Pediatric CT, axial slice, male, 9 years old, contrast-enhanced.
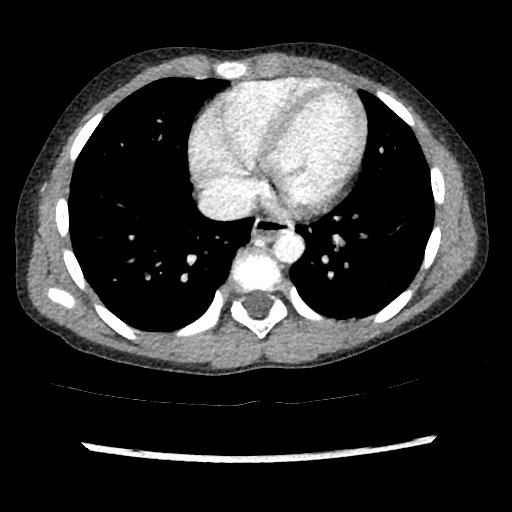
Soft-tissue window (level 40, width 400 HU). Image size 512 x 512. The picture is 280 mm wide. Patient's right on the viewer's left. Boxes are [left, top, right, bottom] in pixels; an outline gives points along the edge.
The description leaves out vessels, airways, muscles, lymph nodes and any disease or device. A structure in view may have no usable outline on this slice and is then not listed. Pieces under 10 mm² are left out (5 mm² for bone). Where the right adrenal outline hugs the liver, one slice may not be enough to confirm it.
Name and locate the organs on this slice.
Right lung: outline 163,78 226,82 201,103 189,126 185,157 190,195 197,211 209,220 235,222 250,218 252,223 249,238 228,253 227,276 216,287 205,310 179,327 152,331 131,325 111,311 86,278 72,245 68,201 76,161 98,125 127,97 with a hole 187,253 198,255 191,268 185,263 with a hole 159,260 162,264 145,282 141,273 151,269 with a hole 183,271 190,273 187,282 181,284 179,275; 84.8 cm²
Heart: outline 302,75 344,82 357,92 361,100 367,121 366,139 359,169 348,189 328,209 305,220 295,221 266,213 219,220 203,214 195,202 188,157 190,131 201,108 219,91 238,82; 65.8 cm²
Spinal canal: outline 253,291 265,292 271,300 271,306 264,315 251,315 246,311 244,307 244,300 246,295
Esophagus: outline 259,216 266,216 287,221 291,224 292,228 286,234 272,240 257,237 252,234 252,228 255,220; 2.2 cm²
Left lung: outline 360,91 382,102 413,133 429,170 433,223 421,262 401,292 372,313 331,317 317,311 302,298 290,278 290,269 308,247 297,229 304,226 310,234 315,222 339,222 343,217 334,209 350,195 362,174 368,145 368,114 with a hole 357,231 370,236 366,240 358,240 354,235 with a hole 336,232 346,241 346,246 337,253 328,240 with a hole 323,253 330,257 327,266 319,260 with a hole 328,269 336,272 331,281 325,276; 51.7 cm²
Bones: [48, 288, 74, 307]; outline 61,199 64,200 66,203 68,218 67,231 63,235 58,230 55,221 55,208 59,200; outline 66,250 73,254 79,265 84,281 84,286 82,288 74,281 66,267 63,259 64,252; outline 98,114 101,114 98,123 75,158 72,159 70,156 70,150 76,136 80,130 94,116; outline 96,306 101,306 113,314 132,331 135,337 132,339 128,338 108,325 100,317 96,310; outline 217,291 221,295 222,304 215,323 207,329 194,334 178,335 178,333 182,329 196,321 207,311 213,302; outline 225,63 242,64 245,67 245,70 242,74 236,77 226,77 217,70 217,67 219,65; outline 278,299 285,306 286,314 277,321 261,338 258,337 246,325 235,319 232,315 232,305 235,301 238,301 246,311 247,315 252,320 264,320 270,314 269,313 272,306; outline 250,254 253,256 259,256 262,254 275,262 279,273 279,280 271,286 271,289 244,289 234,278 234,270 237,261 243,258 245,259; outline 293,287 300,299 313,312 319,316 319,319 310,319 298,312 290,296 290,291; outline 407,291 411,292 409,299 394,315 381,322 375,321 375,317 385,307 401,294; outline 378,92 382,92 399,102 411,115 413,124 410,124 405,121 389,107 379,97; outline 435,228 439,228 440,243 433,260 426,267 424,265 425,250 428,240; outline 433,168 437,168 439,170 444,181 444,198 440,203 435,199 432,190 431,171
Skin surface: outline 290,42 333,44 382,62 429,100 467,145 483,181 488,233 484,266 468,291 434,319 356,355 313,367 262,368 225,375 180,373 105,359 71,346 36,323 22,307 16,288 18,203 46,139 82,88 119,60 155,48 187,46 231,50